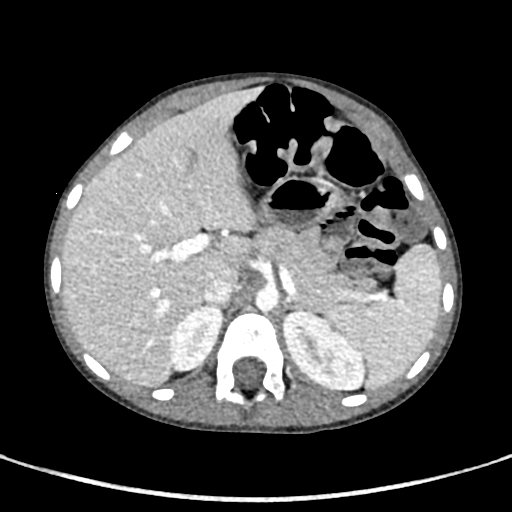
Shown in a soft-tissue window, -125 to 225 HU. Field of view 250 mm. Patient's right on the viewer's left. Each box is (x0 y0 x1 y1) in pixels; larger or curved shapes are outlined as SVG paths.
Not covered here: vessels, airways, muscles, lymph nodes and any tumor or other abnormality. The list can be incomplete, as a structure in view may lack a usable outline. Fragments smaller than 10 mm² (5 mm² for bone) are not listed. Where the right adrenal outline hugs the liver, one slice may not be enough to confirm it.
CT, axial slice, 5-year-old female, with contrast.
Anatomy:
[{"structure": "spinal canal", "location": ["(233 357 264 388)"]},
{"structure": "liver", "location": ["outline M254 87L261 89L232 113L226 125L227 135L238 157L239 181L254 212V226L248 231L202 227L195 234L152 255L154 262L163 259L178 262L204 250L218 238L229 234L245 236L251 240V247L237 267L238 279L232 281L217 277L204 284L202 303L185 315L169 336L170 373L161 384L145 386L129 381L102 364L84 347L68 319L63 293V255L76 207L91 182L153 130L209 100Z"]},
{"structure": "spleen", "location": ["outline M418 244L431 247L438 262L440 297L434 327L425 346L408 367L382 385L366 388L364 355L324 317V313L339 305L392 302L395 299L396 266Z"]},
{"structure": "stomach", "location": ["outline M290 177H302L319 182L338 191L347 199L304 227H285L262 221L257 213L260 201L270 189Z"]},
{"structure": "pancreas", "location": ["outline M271 228H280L294 234L307 261L315 270L343 280L368 279L370 287L365 301L339 302L322 311H314L301 305L296 298V292L286 269L275 258L257 249L254 244L259 233Z"]},
{"structure": "small intestine", "location": ["outline M347 204H354L356 207L353 232L341 248L336 264V272L331 273L317 269L309 261L299 233L332 211Z", "(392 208 427 243)"]},
{"structure": "large intestine", "location": ["outline M269 83L303 86L323 94L335 107L333 116L359 127L377 150L386 171L403 182L411 204L405 212L390 213L399 241L396 246L398 258L388 279L369 274L354 276L339 267L343 250L359 238L356 229L358 203L371 185L348 187L315 167L291 171L270 187H260L247 180L240 148L232 141L228 125L232 116Z"]},
{"structure": "left adrenal gland", "location": ["(282 304 301 312)"]},
{"structure": "right kidney", "location": ["(170 306 222 370)"]},
{"structure": "left kidney", "location": ["outline M292 312H304L322 319L334 332L355 347L364 365V378L360 386L347 390L327 387L312 380L297 366L288 351L282 329L284 318Z"]},
{"structure": "bones", "location": ["(51 258 61 292)", "(66 184 82 208)", "(84 354 109 379)", "(110 132 131 154)", "(152 389 173 400)", "outline M250 313L263 316L274 329L275 339L283 357L280 377L283 385L282 396L277 399L263 384L267 371L266 363L256 355H243L232 364L233 386L229 390L231 393L241 396L243 402L231 401L225 397L218 399L216 397L218 352L229 325L239 316Z", "(258 395 263 399)", "(342 394 366 406)", "(404 174 423 199)", "(407 352 429 377)", "(434 227 446 248)", "(443 284 453 311)"]},
{"structure": "skin surface", "location": ["outline M241 72L332 84L380 108L404 136L437 195L455 237L461 266V309L445 356L430 378L409 398L389 411L355 425L317 433L272 434L200 431L155 421L121 405L93 386L71 362L52 325L44 291V252L56 206L72 176L111 132L159 93L192 80Z"]}]